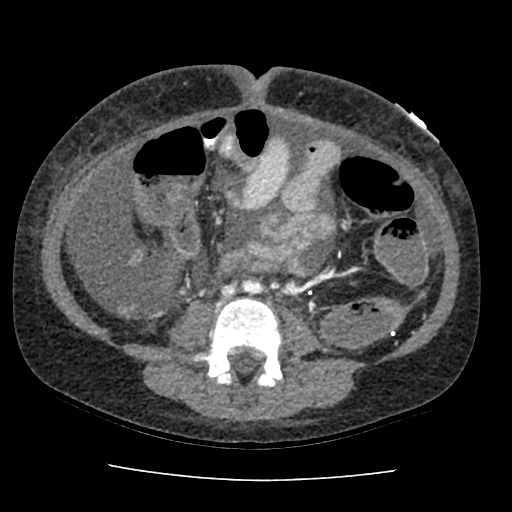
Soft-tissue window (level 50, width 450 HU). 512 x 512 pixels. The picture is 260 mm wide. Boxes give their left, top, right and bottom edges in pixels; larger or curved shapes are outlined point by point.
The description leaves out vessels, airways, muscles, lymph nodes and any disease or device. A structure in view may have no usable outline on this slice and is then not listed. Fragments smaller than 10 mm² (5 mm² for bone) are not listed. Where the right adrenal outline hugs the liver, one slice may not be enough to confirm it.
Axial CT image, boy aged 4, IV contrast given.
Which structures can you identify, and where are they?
Large bowel: outline (192, 122) (203, 138) (208, 169) (196, 197) (196, 217) (203, 242) (196, 255) (184, 259) (160, 228) (146, 227) (138, 221) (132, 195) (130, 158) (142, 140); outline (372, 296) (394, 298) (405, 308) (405, 319) (396, 329) (386, 336) (358, 348) (333, 345) (323, 337) (321, 322) (330, 311) (352, 300); outline (353, 153) (368, 154) (395, 166) (413, 186) (416, 197) (408, 214) (421, 228) (429, 266) (427, 278) (421, 284) (404, 286) (373, 255) (374, 236) (384, 220) (374, 219) (356, 207) (343, 195) (336, 181) (338, 162); area 46.1 cm²
Small bowel: outline (245, 107) (261, 108) (269, 119) (271, 132) (281, 134) (288, 141) (289, 177) (304, 168) (302, 148) (306, 142) (324, 138) (336, 142) (341, 150) (335, 166) (323, 179) (320, 196) (321, 205) (335, 217) (337, 230) (305, 254) (303, 260) (314, 272) (309, 279) (285, 272) (229, 276) (214, 272) (222, 254) (250, 241) (264, 215) (289, 212) (280, 196) (252, 210) (233, 207) (226, 199) (226, 188) (244, 186) (245, 173) (216, 151) (208, 152) (197, 123); area 35.5 cm²
Bone: outline (242, 299) (255, 300) (264, 304) (276, 321) (276, 329) (280, 337) (277, 360) (281, 378) (275, 378) (272, 386) (261, 385) (258, 382) (261, 375) (265, 373) (264, 364) (267, 356) (253, 346) (237, 345) (226, 354) (229, 369) (225, 373) (230, 376) (228, 383) (220, 383) (216, 376) (209, 376) (210, 365) (206, 359) (201, 358) (211, 353) (213, 332) (221, 311) (229, 303)
Body surface (skin): outline (203, 64) (233, 65) (257, 72) (299, 68) (341, 78) (363, 86) (410, 112) (409, 117) (419, 129) (434, 142) (439, 142) (459, 173) (473, 207) (479, 245) (480, 303) (469, 357) (457, 378) (438, 397) (410, 411) (335, 435) (281, 443) (218, 443) (146, 429) (92, 409) (55, 391) (29, 367) (14, 327) (12, 275) (18, 220) (36, 172) (66, 131) (116, 90) (156, 72)